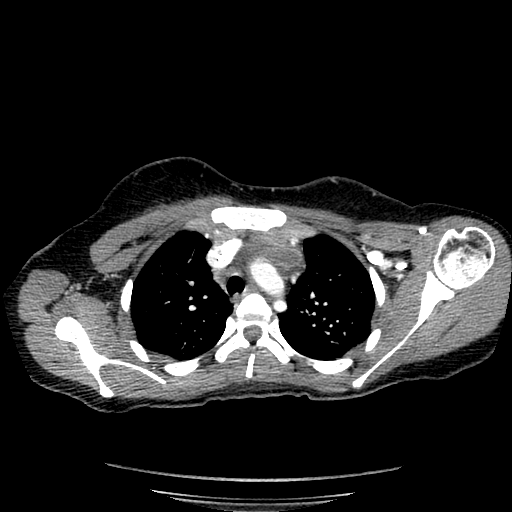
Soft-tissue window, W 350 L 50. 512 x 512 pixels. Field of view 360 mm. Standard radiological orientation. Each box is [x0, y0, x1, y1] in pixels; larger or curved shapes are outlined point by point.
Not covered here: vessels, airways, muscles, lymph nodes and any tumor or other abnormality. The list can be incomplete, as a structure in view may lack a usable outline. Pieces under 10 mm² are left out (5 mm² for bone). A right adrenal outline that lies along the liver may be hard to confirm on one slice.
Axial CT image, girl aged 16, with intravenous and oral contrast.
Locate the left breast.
Outline 325,176 341,176 354,179 397,200 404,204 405,208 396,212 366,213 310,205 297,199 296,190 300,185.
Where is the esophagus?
At [243, 285, 258, 296].
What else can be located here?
- Spinal canal: outline 252,325 257,326 261,331 260,336 254,341 246,339 243,333 243,330 246,327
- Right lung: outline 181,232 194,232 208,241 204,259 211,279 227,297 229,307 223,330 215,342 188,357 183,350 185,341 179,353 143,345 132,317 132,292 138,276 156,252 with a hole 186,279 193,279 194,286 189,286 with a hole 190,303 197,307 193,312 187,309
- Left lung: outline 319,234 334,238 353,253 366,269 375,296 369,334 334,359 313,359 296,351 283,336 278,317 287,307 286,296 290,287 305,267 302,244 307,238
- Right breast: outline 171,157 191,157 205,162 221,175 222,186 212,191 162,201 125,215 116,217 104,215 102,205 106,197 123,178 142,166
- Bones: outline 64,317 71,317 81,324 88,335 93,348 100,355 109,360 119,360 145,368 160,377 165,381 165,383 160,383 141,371 129,366 108,362 102,364 99,367 98,372 101,380 113,394 108,397 102,395 100,393 97,380 83,364 79,354 77,353 78,350 76,346 71,342 59,339 55,334 57,323; outline 129,280 132,283 132,287 128,308 125,310 121,304 121,296 122,290; outline 132,340 137,342 142,347 147,356 147,361 141,360 135,354 130,345 130,342; outline 189,360 195,360 196,367 193,371 185,375 175,376 167,371 165,368 170,363 183,362; outline 226,206 251,207 269,210 277,209 285,214 286,219 282,225 271,227 267,231 254,230 249,228 232,229 223,222 214,222 211,216 211,213 214,209; outline 252,293 259,294 265,300 271,309 271,315 267,322 270,323 275,319 277,320 279,332 295,352 288,356 289,359 286,363 282,363 265,346 256,344 262,335 262,328 255,323 247,325 243,329 243,337 249,345 246,347 240,346 233,350 222,362 216,359 216,352 229,339 226,338 219,343 229,317 236,322 266,321 265,315 256,311 248,311 241,315 236,314 236,308 245,297 244,295; [246, 355, 254, 377]; outline 342,358 348,358 351,362 345,369 334,374 324,374 314,367 316,363 315,361 333,361; outline 467,227 479,228 491,238 495,250 492,264 479,279 466,287 454,289 451,298 440,300 428,317 404,342 380,363 361,385 354,386 352,383 401,342 415,325 426,273 430,271 436,274 433,261 442,236 449,229 461,233; outline 376,329 380,331 379,339 374,347 371,350 367,351 365,348 367,340 370,334; outline 370,268 372,268 375,271 384,287 385,298 381,305 378,303 376,297 369,272
- Skin surface: outline 180,156 201,160 245,184 293,186 321,177 342,176 408,204 447,204 492,218 510,233 511,282 510,296 490,354 480,363 446,378 405,381 359,397 336,400 280,395 212,401 192,407 140,407 110,413 41,386 30,375 16,344 4,303 6,289 34,253 87,218 123,177 150,162